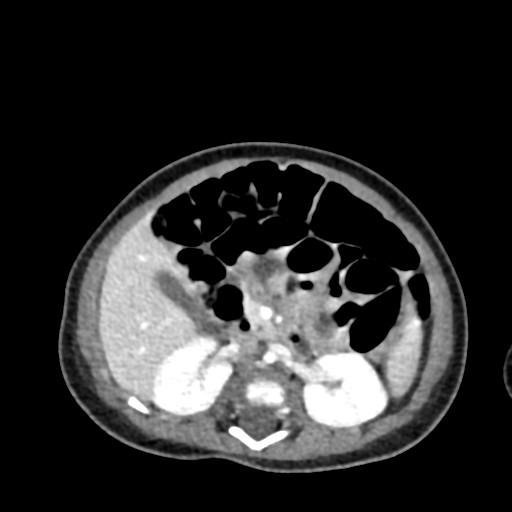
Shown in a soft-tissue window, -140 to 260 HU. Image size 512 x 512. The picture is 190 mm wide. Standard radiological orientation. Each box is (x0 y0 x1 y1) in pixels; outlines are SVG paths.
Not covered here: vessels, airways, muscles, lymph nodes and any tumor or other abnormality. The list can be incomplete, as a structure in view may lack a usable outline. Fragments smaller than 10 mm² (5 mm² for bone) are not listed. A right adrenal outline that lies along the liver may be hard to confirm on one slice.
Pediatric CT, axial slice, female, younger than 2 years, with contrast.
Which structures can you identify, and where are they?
| Structure | Location |
|---|---|
| Liver | outline M147 213L151 233L176 269L175 272L159 270L154 276V287L186 318L195 334L186 337L158 362L151 376L150 400L146 403L123 389L110 371L100 340L99 302L104 271L114 248Z |
| Large bowel | outline M261 158L296 162L337 180L395 222L423 259L431 292V320L424 323L404 279L392 266L365 256L357 245L320 239L311 232L306 220L288 219L270 208L259 207L253 191L242 195L224 193L220 198V206L233 216V220L207 244V248L226 265L227 274L214 288L206 309L180 276L171 254L152 232V213L160 204L194 184Z |
| Right kidney | outline M193 336L217 341L219 343L210 358L227 361L232 365L233 371L210 407L198 413L182 416L161 408L153 401L152 381L161 362Z |
| Gallbladder | outline M162 271L171 272L180 280L192 297L219 327L220 332L217 335L205 336L199 333L184 313L158 290L155 279L158 273Z |
| Duodenum | outline M226 281L235 283L242 290L244 295L242 308L248 320L263 325L281 324L286 321L296 322L313 334L317 343V352L308 359H299L281 341L269 343L261 353H251L236 345L209 313L216 289Z |
| Small bowel | outline M249 193H253L258 209L270 210L289 221L306 222L308 231L315 238L329 244L360 248L365 258L390 266L401 277L411 307L391 337L378 369L358 352L336 350L319 353L318 340L309 327L285 317L270 305L249 296L236 281L225 278L230 269L228 265L209 247L236 217L222 206L221 200L226 194L240 198Z |
| Vertebral canal | (239 403 277 437) |
| Pancreas | (243 298 267 323) |
| Left kidney | outline M336 352L362 356L378 375L386 401L383 410L374 418L348 427H330L314 421L308 415L303 399L304 384L314 382L326 388H334L342 382L338 377L314 365L320 356Z |
| Spleen | (382 309 423 399) |
| Bone | (128 396 147 412); (229 426 287 450); (247 382 283 404) |
| Body surface (skin) | outline M226 144H291L354 160L400 190L435 232L463 292L467 312V359L461 383L447 412L412 447L374 463L315 473H275L228 461L172 459L135 449L115 439L101 429L72 396L60 367L58 330L66 282L80 249L106 215L145 178L179 158Z |